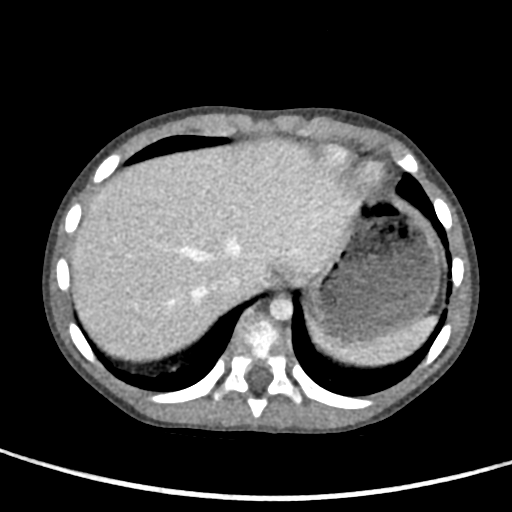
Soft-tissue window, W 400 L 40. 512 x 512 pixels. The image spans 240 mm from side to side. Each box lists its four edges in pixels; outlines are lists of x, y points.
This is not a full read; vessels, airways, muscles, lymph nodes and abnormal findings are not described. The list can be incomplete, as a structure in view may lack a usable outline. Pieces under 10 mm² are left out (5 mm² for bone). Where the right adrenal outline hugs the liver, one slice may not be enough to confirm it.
Transverse CT slice, male, 4 years old, with contrast.
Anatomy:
The liver is at outline (274, 138) (307, 146) (313, 164) (327, 181) (342, 190) (359, 194) (345, 229) (324, 266) (315, 272) (304, 273) (286, 262) (272, 265) (258, 291) (225, 309) (194, 339) (159, 357) (129, 359) (100, 346) (86, 329) (76, 307) (72, 251) (82, 220) (103, 186) (124, 170) (149, 160). Right lung: outline (234, 310) (239, 314) (223, 351) (213, 366) (199, 380) (186, 387) (173, 390) (145, 389) (128, 383) (117, 376) (107, 363) (107, 361) (116, 370) (150, 378) (174, 373) (188, 366) (197, 357) (204, 346) (206, 336) (224, 316); outline (171, 136) (202, 136) (206, 138) (223, 139) (225, 141) (222, 143) (217, 143) (215, 145) (205, 145) (202, 147) (172, 151) (170, 153) (155, 155) (153, 157) (148, 157) (139, 161) (130, 161) (134, 155) (146, 147) (159, 140) (169, 138). Spinal canal at outline (255, 365) (265, 366) (269, 370) (270, 382) (265, 387) (256, 388) (251, 386) (247, 381) (246, 378) (248, 370). Esophagus: outline (275, 269) (288, 270) (298, 274) (302, 278) (302, 283) (299, 286) (294, 286) (284, 282) (276, 289) (272, 287) (269, 283) (269, 275) (271, 271). Left lung: outline (297, 305) (301, 309) (303, 325) (313, 349) (331, 366) (340, 370) (355, 373) (376, 372) (404, 362) (426, 345) (425, 352) (404, 377) (383, 389) (359, 395) (345, 395) (331, 391) (312, 379) (296, 356) (292, 341) (292, 323); outline (404, 175) (409, 175) (421, 187) (427, 199) (433, 207) (435, 217) (442, 229) (443, 237) (439, 235) (432, 220) (412, 202) (402, 196) (397, 191) (398, 184). Spleen at outline (429, 316) (435, 316) (435, 322) (428, 336) (418, 346) (398, 359) (378, 365) (348, 363) (329, 355) (315, 343) (308, 321) (309, 318) (313, 318) (321, 336) (330, 343) (340, 347) (353, 347) (378, 343) (393, 338). Stomach: outline (371, 192) (395, 199) (422, 224) (437, 253) (439, 284) (430, 308) (410, 326) (378, 341) (340, 345) (327, 339) (320, 331) (310, 284) (332, 257) (358, 202). Heart at outline (325, 144) (346, 146) (381, 158) (391, 168) (391, 178) (385, 185) (370, 191) (353, 191) (336, 185) (320, 172) (314, 161) (314, 151). Bones at left=56, top=259, right=69, bottom=289; left=65, top=205, right=81, bottom=232; left=70, top=324, right=92, bottom=360; left=94, top=155, right=118, bottom=182; outline (219, 360) (223, 362) (223, 371) (209, 391) (204, 395) (182, 402) (158, 402) (153, 399) (153, 397) (155, 396) (183, 390) (196, 384) (213, 369); outline (240, 356) (250, 359) (243, 375) (243, 378) (247, 384) (247, 388) (245, 391) (242, 392) (234, 389) (227, 390) (225, 388) (225, 383) (232, 372) (232, 361) (235, 357); left=248, top=399, right=266, bottom=416; outline (261, 322) (266, 322) (275, 332) (275, 338) (269, 345) (266, 356) (264, 357) (258, 356) (254, 352) (254, 346) (249, 340) (249, 336) (252, 335) (253, 331) (259, 333) (262, 330) (266, 329) (265, 326) (263, 327) (261, 325); outline (278, 356) (283, 357) (285, 360) (284, 373) (292, 387) (293, 393) (298, 394) (300, 398) (298, 402) (291, 395) (286, 393) (279, 392) (271, 394) (268, 391) (268, 387) (274, 378) (272, 367) (268, 360) (271, 357); outline (297, 364) (303, 372) (321, 388) (333, 394) (353, 399) (366, 400) (370, 403) (360, 408) (341, 408) (328, 405) (309, 397) (293, 374) (294, 366); left=398, top=154, right=417, bottom=171; left=427, top=325, right=450, bottom=363; left=434, top=199, right=451, bottom=228; left=452, top=258, right=463, bottom=285. The skin surface is at outline (197, 106) (262, 110) (323, 107) (370, 116) (410, 139) (453, 192) (467, 221) (477, 257) (479, 294) (475, 320) (465, 345) (447, 370) (391, 415) (358, 429) (336, 433) (270, 434) (154, 427) (130, 416) (102, 395) (61, 352) (44, 308) (42, 269) (50, 227) (62, 199) (83, 168) (114, 138) (148, 119).